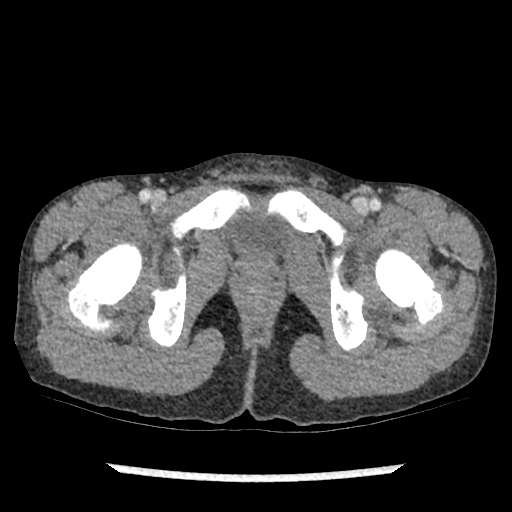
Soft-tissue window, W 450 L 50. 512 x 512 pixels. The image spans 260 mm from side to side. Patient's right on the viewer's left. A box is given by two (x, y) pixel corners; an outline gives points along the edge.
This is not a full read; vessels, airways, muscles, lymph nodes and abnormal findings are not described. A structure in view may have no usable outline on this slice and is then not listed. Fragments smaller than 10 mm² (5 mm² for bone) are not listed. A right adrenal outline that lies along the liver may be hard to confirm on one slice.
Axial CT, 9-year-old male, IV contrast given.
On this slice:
- Right proximal femur: outline (122, 244) (132, 245) (139, 250) (142, 258) (139, 275) (131, 289) (120, 299) (113, 303) (98, 304) (97, 319) (104, 321) (112, 318) (111, 324) (101, 329) (88, 327) (70, 310) (69, 294) (76, 287) (81, 275) (99, 256)
- Urinary bladder: outline (253, 199) (264, 200) (267, 204) (267, 213) (269, 215) (280, 215) (285, 221) (286, 234) (284, 244) (280, 253) (276, 256) (244, 255) (239, 254) (234, 248) (230, 231) (230, 219) (239, 209) (249, 211) (250, 203)
- Prostate: outline (243, 257) (265, 258) (271, 260) (276, 267) (275, 274) (270, 279) (266, 280) (245, 279) (239, 274) (237, 270) (237, 262) (240, 258)
- Rectum: outline (246, 282) (257, 282) (267, 284) (272, 289) (272, 298) (269, 308) (263, 321) (257, 327) (252, 326) (249, 322) (238, 297) (238, 290) (240, 286)
- Left proximal femur: outline (388, 249) (399, 250) (406, 254) (433, 282) (433, 289) (441, 297) (442, 307) (440, 312) (427, 321) (423, 323) (419, 321) (414, 302) (409, 306) (402, 307) (387, 297) (378, 285) (375, 274) (376, 263) (380, 255)
- Other bones: outline (182, 275) (185, 277) (186, 283) (186, 301) (182, 330) (178, 338) (170, 346) (161, 345) (152, 338) (149, 331) (148, 319) (155, 306) (155, 299) (152, 292) (156, 289) (165, 291) (175, 288) (179, 277); outline (221, 189) (230, 189) (243, 194) (246, 197) (249, 206) (241, 205) (238, 207) (219, 227) (213, 229) (192, 227) (180, 237) (177, 237) (172, 225) (175, 221) (205, 198); outline (289, 190) (302, 193) (339, 224) (344, 232) (343, 239) (338, 245) (336, 245) (321, 229) (317, 229) (313, 232) (299, 230) (279, 212) (268, 211) (270, 200) (276, 194); outline (340, 256) (341, 261) (336, 270) (339, 283) (344, 290) (353, 290) (363, 298) (361, 310) (362, 316) (367, 323) (365, 338) (360, 344) (348, 350) (344, 349) (335, 338) (330, 311) (330, 281) (333, 276) (333, 261)
- Skin surface: outline (233, 153) (291, 156) (355, 178) (415, 184) (439, 192) (469, 211) (489, 238) (496, 269) (491, 340) (485, 361) (475, 377) (450, 395) (405, 411) (348, 423) (311, 426) (246, 417) (224, 423) (153, 419) (90, 405) (36, 381) (18, 348) (15, 320) (22, 246) (41, 209) (56, 196) (89, 180) (173, 171)